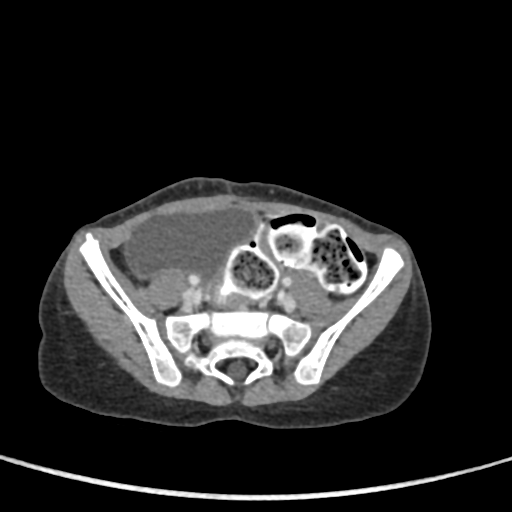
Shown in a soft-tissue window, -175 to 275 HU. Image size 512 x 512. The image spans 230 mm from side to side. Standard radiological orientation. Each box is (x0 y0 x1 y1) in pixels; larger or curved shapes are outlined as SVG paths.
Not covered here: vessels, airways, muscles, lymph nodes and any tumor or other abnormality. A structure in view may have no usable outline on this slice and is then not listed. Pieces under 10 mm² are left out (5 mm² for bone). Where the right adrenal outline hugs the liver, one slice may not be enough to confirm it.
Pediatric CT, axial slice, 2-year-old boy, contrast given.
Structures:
[{"structure": "large intestine", "location": ["outline M267 213H308L327 223L342 225L365 253L364 282L353 293L332 292L321 286L312 271L288 267L278 285L265 298L240 303L229 309L214 305L211 297L222 287L232 248L252 241Z"]},
{"structure": "urinary bladder", "location": ["outline M227 204L254 209L260 223L249 241L231 247L216 292L202 291L201 278L197 274L182 273L176 269L163 271L146 280L136 277L123 248L138 222L160 212L198 211Z"]},
{"structure": "bones", "location": ["outline M88 235L98 243L111 274L135 308L154 321L159 337L180 374V379L175 385H167L156 378L146 349L134 325L103 287L86 261L80 248Z", "outline M220 312H262L269 316H284L306 325L309 337L298 352L290 355L280 336L272 332L263 335L259 348L270 362L271 371L248 381L258 365L257 362L245 355H231L218 360L214 366L229 378L230 381L227 382L206 374L188 360L189 356L205 358L216 347L215 334L210 327L198 330L191 337L185 351L172 344L166 328V320L172 316L212 315Z", "outline M389 248L400 256L402 260L401 267L387 285L345 325L327 355L318 381L315 383H301L298 381L295 372L301 360L312 350L321 334L340 320L362 296L376 274L384 251Z"]},
{"structure": "skin surface", "location": ["outline M193 177L285 186L381 224L407 243L425 286L431 329L421 377L399 406L370 419L313 429H268L236 422L176 427L87 411L58 399L45 387L38 370L39 307L48 276L65 246L85 225L165 186Z"]}]